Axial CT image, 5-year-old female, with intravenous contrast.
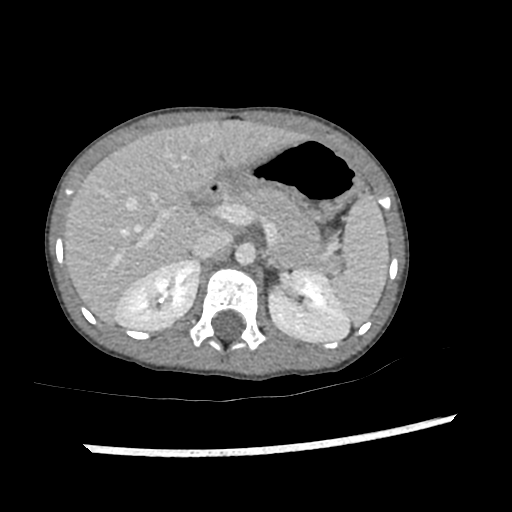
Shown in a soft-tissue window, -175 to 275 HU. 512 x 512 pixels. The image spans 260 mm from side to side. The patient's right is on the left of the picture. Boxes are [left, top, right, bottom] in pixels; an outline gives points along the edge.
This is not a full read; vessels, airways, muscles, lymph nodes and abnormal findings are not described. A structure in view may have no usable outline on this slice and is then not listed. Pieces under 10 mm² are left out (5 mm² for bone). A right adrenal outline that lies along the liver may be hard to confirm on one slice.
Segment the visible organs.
Liver: outline 210,120 261,123 307,135 222,169 194,191 189,196 190,204 210,218 214,222 213,227 195,238 188,257 153,267 131,280 115,301 115,324 103,322 80,298 66,262 65,221 78,187 97,163 122,146 164,128. Right kidney: outline 188,259 196,259 199,262 199,284 190,308 180,320 166,329 157,331 133,329 116,321 116,304 130,283 156,268. Duodenum: [190, 173, 228, 204]. Spinal canal: [212, 308, 245, 340]. The stomach is at outline 309,138 321,140 340,152 365,181 363,190 327,221 313,219 284,191 249,183 233,169. The pancreas is at outline 260,187 279,190 299,205 321,234 324,254 327,256 333,253 340,258 342,263 340,272 327,274 319,267 309,264 288,268 272,263 270,255 276,243 277,226 235,200 240,193. Left kidney: outline 304,266 312,266 321,271 349,320 350,327 339,341 304,341 284,333 271,319 268,303 271,287 278,285 288,297 298,301 300,297 291,284 290,275 296,268. Spleen: outline 365,195 371,195 376,200 383,217 388,242 388,269 383,291 375,307 367,319 356,327 339,301 330,280 345,270 342,242 346,221 354,202. The bones are at [56, 239, 62, 262]; [81, 307, 95, 323]; [127, 330, 148, 339]; outline 221,270 239,272 248,277 255,286 257,295 255,320 258,331 265,339 254,349 251,349 241,337 246,328 245,318 233,308 221,309 213,315 210,321 213,334 204,338 199,345 195,345 190,334 191,329 202,316 204,299 208,292 208,282 216,272; [210, 341, 219, 349]; [233, 344, 244, 348]; [325, 342, 337, 348]; [358, 322, 370, 334]; [378, 197, 390, 208]; [389, 259, 397, 278]. The skin surface is at outline 183,106 268,106 307,112 351,134 386,171 404,215 408,240 407,276 387,327 374,344 349,365 320,375 266,380 151,369 100,350 85,339 66,317 50,279 45,251 48,211 62,175 85,147 110,129 141,114.